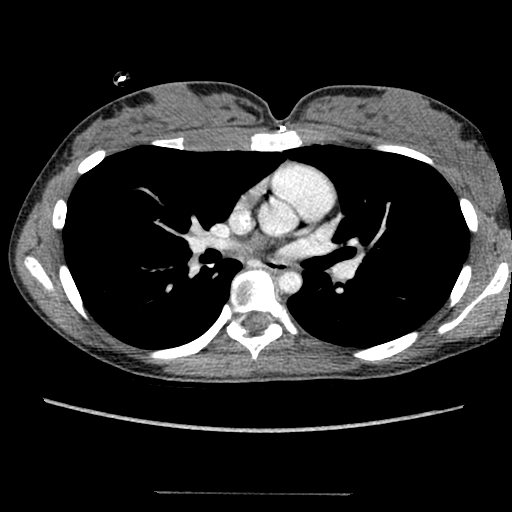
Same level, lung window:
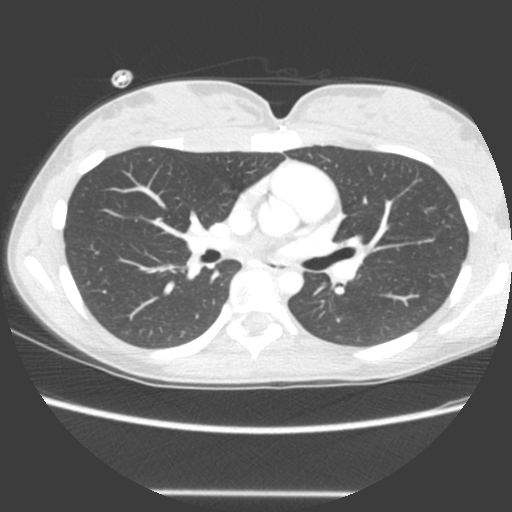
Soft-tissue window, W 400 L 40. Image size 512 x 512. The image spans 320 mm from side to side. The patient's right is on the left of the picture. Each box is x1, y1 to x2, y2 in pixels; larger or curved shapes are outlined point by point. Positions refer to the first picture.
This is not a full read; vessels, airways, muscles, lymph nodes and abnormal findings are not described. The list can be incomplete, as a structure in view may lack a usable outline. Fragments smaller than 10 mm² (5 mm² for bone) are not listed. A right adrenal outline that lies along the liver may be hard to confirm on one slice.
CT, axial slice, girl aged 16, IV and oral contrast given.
Structures:
The right breast is at outline [182, 82, 219, 82, 240, 86, 265, 102, 268, 119, 258, 126, 201, 127, 117, 137, 71, 159, 61, 155, 61, 147, 70, 133, 100, 108, 146, 88]. Right lung at outline [139, 146, 183, 152, 271, 154, 271, 170, 239, 194, 222, 221, 205, 227, 191, 212, 189, 226, 184, 233, 170, 227, 160, 217, 150, 221, 185, 241, 190, 252, 185, 262, 189, 280, 204, 267, 213, 268, 218, 263, 201, 260, 207, 250, 219, 253, 218, 262, 236, 260, 240, 264, 229, 281, 229, 294, 215, 320, 200, 335, 170, 347, 139, 347, 123, 341, 101, 325, 80, 294, 64, 249, 68, 201, 78, 181, 109, 156] with a hole [139, 184, 157, 194, 164, 206, 139, 190, 122, 191] with a hole [170, 263, 175, 266, 173, 272, 150, 273, 139, 268, 141, 265, 157, 267] with a hole [169, 281, 174, 283, 174, 287, 165, 294, 163, 289] with a hole [153, 297, 155, 299, 152, 302, 146, 304, 131, 317, 129, 316, 137, 307]. The spinal canal is at x1=243 y1=311 x2=267 y2=332. Heart at outline [291, 162, 311, 166, 328, 178, 336, 197, 335, 214, 329, 227, 313, 239, 287, 246, 269, 245, 256, 239, 248, 230, 243, 218, 243, 201, 258, 182]. Esophagus: x1=262 y1=258 x2=290 y2=272. Left lung at outline [307, 146, 340, 146, 405, 156, 430, 166, 455, 195, 469, 235, 467, 254, 445, 300, 410, 331, 374, 345, 341, 345, 307, 331, 288, 308, 288, 301, 304, 285, 306, 268, 303, 262, 327, 256, 347, 246, 355, 250, 350, 257, 321, 270, 329, 277, 333, 290, 342, 294, 362, 261, 383, 247, 375, 245, 388, 228, 392, 204, 391, 200, 385, 201, 379, 227, 368, 243, 364, 244, 358, 235, 342, 241, 334, 240, 346, 216, 334, 182, 319, 167, 288, 156, 288, 150] with a hole [410, 294, 412, 296, 405, 303, 391, 297]. Left breast: outline [346, 85, 384, 86, 413, 92, 447, 106, 468, 120, 486, 141, 499, 167, 505, 189, 500, 208, 495, 212, 483, 210, 457, 167, 431, 149, 343, 127, 298, 122, 292, 118, 296, 106, 306, 95, 321, 88]. Bones: outline [29, 257, 35, 259, 44, 271, 51, 282, 52, 287, 50, 289, 47, 288, 33, 275, 27, 267, 25, 262]; x1=52 y1=200 x2=66 y2=228; outline [63, 266, 68, 270, 79, 294, 84, 316, 74, 307, 63, 288, 59, 275, 60, 269]; outline [97, 151, 104, 152, 103, 158, 88, 170, 81, 173, 79, 172, 78, 166, 81, 162]; x1=153 y1=138 x2=183 y2=148; outline [226, 305, 230, 309, 230, 317, 221, 326, 216, 334, 198, 351, 192, 354, 175, 358, 153, 357, 153, 354, 155, 352, 182, 346, 203, 335, 216, 322]; outline [233, 321, 246, 331, 242, 335, 247, 338, 258, 337, 263, 335, 265, 330, 271, 324, 277, 324, 281, 328, 281, 334, 265, 345, 258, 352, 257, 356, 254, 359, 252, 357, 251, 352, 243, 344, 228, 334, 227, 327]; outline [253, 270, 261, 270, 269, 277, 273, 290, 273, 297, 285, 311, 289, 321, 295, 328, 295, 333, 289, 331, 281, 319, 269, 311, 250, 310, 241, 312, 235, 310, 235, 305, 232, 301, 233, 282, 239, 275] with a hole [247, 279, 252, 286, 250, 289, 252, 294, 244, 306, 239, 306, 235, 300, 235, 290, 241, 282]; x1=251 y1=130 x2=301 y2=150; outline [411, 333, 416, 334, 415, 339, 407, 347, 388, 357, 378, 360, 366, 360, 355, 355, 364, 350, 390, 342]; outline [390, 145, 412, 149, 428, 157, 431, 160, 431, 162, 430, 163, 402, 153, 388, 151, 380, 148, 381, 146]; outline [502, 263, 505, 263, 508, 269, 508, 274, 503, 287, 497, 293, 486, 295, 478, 301, 462, 320, 452, 328, 440, 332, 439, 329, 444, 324, 449, 323, 457, 318, 483, 292, 492, 280, 500, 264]; outline [466, 266, 468, 266, 470, 269, 470, 279, 460, 298, 454, 304, 452, 304, 452, 290, 460, 273]; outline [462, 199, 466, 199, 472, 205, 476, 214, 477, 228, 474, 231, 470, 229, 468, 226, 462, 212, 460, 205]. Skin surface at outline [190, 80, 211, 80, 240, 86, 258, 96, 278, 115, 286, 114, 304, 96, 319, 88, 365, 84, 418, 92, 465, 117, 483, 135, 498, 162, 510, 214, 510, 298, 496, 336, 474, 351, 400, 377, 218, 384, 162, 381, 133, 375, 93, 357, 54, 331, 25, 301, 10, 273, 10, 237, 26, 195, 61, 142, 94, 111, 127, 92].